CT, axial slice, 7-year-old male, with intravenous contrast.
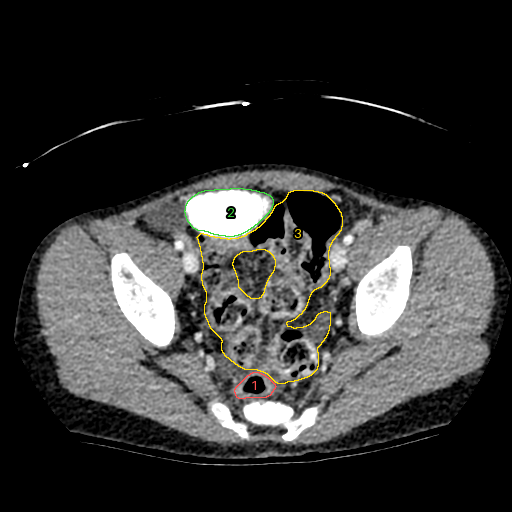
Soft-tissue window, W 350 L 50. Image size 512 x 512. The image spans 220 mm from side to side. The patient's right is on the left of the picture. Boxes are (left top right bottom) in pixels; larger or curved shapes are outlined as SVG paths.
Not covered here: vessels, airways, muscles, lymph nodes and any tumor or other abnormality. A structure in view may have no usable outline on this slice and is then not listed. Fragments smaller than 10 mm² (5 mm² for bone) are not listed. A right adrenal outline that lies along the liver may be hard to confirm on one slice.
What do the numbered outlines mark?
1: rectum
2: small intestine
3: large intestine
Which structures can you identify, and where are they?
Small intestine: outline M230 188L264 192L272 197V207L257 224L238 235H218L193 228L187 221L184 212L187 201L204 190Z; 6.2 cm²
Large intestine: outline M293 190L326 194L341 212L342 226L329 247V278L311 293L302 313L286 323L294 328L302 327L318 313L330 312L328 333L317 348V369L307 377L277 383L262 371L238 366L222 352V341L210 328L204 314L203 263L196 237L200 233L228 239L243 236L258 227L274 206Z with a hole M257 249L268 251L275 265L261 296L251 298L238 286L232 263L241 252Z; 31.9 cm²
Rectum: (234 372 276 398); 1.5 cm²
Bones: outline M119 253L127 254L137 268L169 296L174 311V332L167 344L160 346L146 339L121 310L111 279L112 258Z; (212 403 247 437); outline M254 402H258L261 405L266 402H273L291 408L292 414L289 419L292 422L299 419L309 408H315L317 412L313 424L304 428L292 440H285L282 436L288 431V429L283 423H256L245 416L244 407Z; outline M398 246H407L410 249L412 271L409 279L408 298L403 311L387 329L379 334H365L357 324L356 291L369 272Z
Skin surface: outline M250 163L300 166L392 194L432 202L467 217L493 241L510 267V303L481 375L459 409L445 423L402 439L346 451L265 459H210L84 435L69 427L52 409L22 358L15 333L24 275L43 239L60 224L80 214L136 198L209 170Z